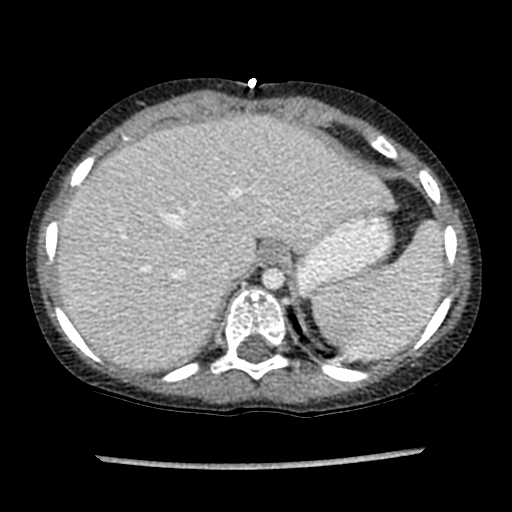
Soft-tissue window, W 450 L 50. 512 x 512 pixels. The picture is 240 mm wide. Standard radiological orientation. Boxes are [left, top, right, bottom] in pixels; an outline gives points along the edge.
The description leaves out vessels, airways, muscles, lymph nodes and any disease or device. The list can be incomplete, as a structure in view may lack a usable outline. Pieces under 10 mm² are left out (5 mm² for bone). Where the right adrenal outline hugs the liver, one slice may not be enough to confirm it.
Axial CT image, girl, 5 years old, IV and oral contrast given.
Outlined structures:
[{"structure": "spinal canal", "location": ["outline 251,336 262,337 268,342 270,346 269,353 267,356 255,362 244,359 240,352 243,342 248,337"]},
{"structure": "esophagus", "location": ["outline 266,246 270,246 272,248 280,248 286,251 290,256 291,262 288,264 274,265 266,265 262,263 260,261 260,257 262,250"]},
{"structure": "liver", "location": ["outline 242,116 272,117 303,128 332,151 379,177 390,190 394,206 354,215 320,234 303,249 262,239 248,265 223,296 207,337 189,359 176,365 153,368 119,365 107,360 75,328 60,292 58,247 72,198 105,157 132,141 176,126"]},
{"structure": "spleen", "location": ["outline 428,220 437,221 440,227 443,279 427,322 408,345 380,358 350,357 334,350 318,334 310,308 312,293 322,285 353,278 395,262"]},
{"structure": "stomach", "location": ["outline 378,213 389,216 394,224 393,246 386,261 379,267 320,285 304,294 295,277 295,266 301,252 337,224"]},
{"structure": "bones", "location": ["[45, 222, 58, 259]", "outline 57,309 61,310 65,314 83,340 85,345 99,359 98,360 95,360 86,355 67,336 62,329 58,317 56,315", "[71, 158, 93, 185]", "[165, 364, 196, 381]", "outline 245,290 261,290 270,294 279,304 283,318 284,333 279,343 271,342 255,329 251,330 235,348 237,357 251,364 258,364 277,355 285,359 284,366 268,370 258,378 254,378 243,369 236,367 230,367 218,374 211,371 211,365 228,353 226,327 230,306", "outline 327,365 335,365 338,367 360,372 365,376 359,380 351,382 337,380 328,375 324,371 324,366", "[372, 136, 396, 157]", "outline 447,298 449,299 449,306 440,324 435,331 421,345 416,348 415,345 421,339 431,317 443,301", "[419, 171, 439, 202]", "[444, 226, 456, 262]"]},
{"structure": "skin surface", "location": ["outline 202,77 257,82 308,81 353,90 392,111 432,150 467,205 481,256 481,295 477,315 466,341 449,362 407,391 377,405 338,413 281,414 245,410 188,413 149,407 84,382 59,361 36,319 26,276 28,228 44,186 77,137 112,105 155,84"]}]